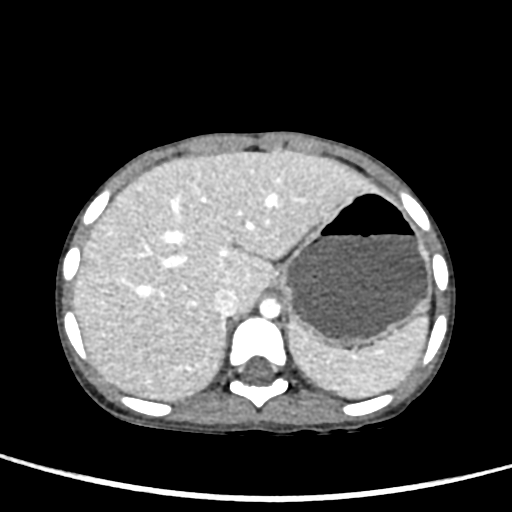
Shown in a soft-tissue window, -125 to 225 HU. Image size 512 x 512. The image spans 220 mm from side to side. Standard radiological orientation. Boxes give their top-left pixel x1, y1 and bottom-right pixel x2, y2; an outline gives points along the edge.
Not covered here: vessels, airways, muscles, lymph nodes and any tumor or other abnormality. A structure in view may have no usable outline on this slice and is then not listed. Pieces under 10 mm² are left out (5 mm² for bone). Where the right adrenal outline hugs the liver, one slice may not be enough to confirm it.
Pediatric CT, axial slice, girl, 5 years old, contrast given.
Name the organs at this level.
Spinal canal, liver, spleen and stomach.
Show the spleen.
Outline [422, 314, 429, 316, 428, 330, 421, 355, 411, 372, 392, 389, 364, 398, 343, 397, 316, 384, 296, 365, 288, 345, 290, 320, 324, 344, 356, 350, 383, 340].
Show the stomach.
Outline [369, 190, 378, 190, 393, 197, 417, 228, 431, 266, 431, 298, 420, 313, 377, 339, 360, 345, 336, 345, 319, 338, 291, 317, 280, 271, 284, 262, 343, 201].
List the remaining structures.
Spinal canal: x1=241 y1=355 x2=273 y2=385
Liver: outline [237, 152, 304, 152, 323, 156, 351, 168, 375, 187, 354, 191, 341, 199, 277, 260, 262, 291, 227, 320, 221, 361, 209, 384, 177, 400, 154, 400, 122, 391, 104, 379, 93, 366, 78, 324, 75, 286, 88, 238, 118, 193, 146, 170, 179, 157]
Skeleton: x1=63 y1=248 x2=80 y2=279; x1=64 y1=312 x2=85 y2=357; x1=83 y1=191 x2=109 y2=223; outline [125, 397, 164, 404, 168, 406, 170, 410, 166, 414, 157, 416, 145, 414, 132, 409, 126, 405, 122, 401, 122, 399]; x1=230 y1=318 x2=285 y2=365; outline [277, 379, 286, 381, 287, 387, 281, 393, 268, 398, 260, 406, 257, 406, 245, 396, 234, 393, 230, 389, 230, 384, 234, 381, 238, 381, 247, 386, 266, 387, 270, 386]; outline [383, 395, 391, 396, 390, 401, 383, 407, 372, 412, 362, 415, 350, 415, 347, 414, 343, 409, 347, 405, 370, 400]; x1=401 y1=193 x2=429 y2=229; x1=424 y1=316 x2=446 y2=363; x1=433 y1=254 x2=448 y2=289
Outer skin contour: outline [265, 131, 302, 132, 358, 148, 399, 176, 429, 212, 447, 246, 455, 284, 453, 328, 437, 372, 426, 388, 397, 415, 342, 433, 194, 433, 147, 427, 114, 417, 100, 407, 77, 380, 58, 332, 56, 271, 74, 220, 106, 179, 143, 152, 201, 134]